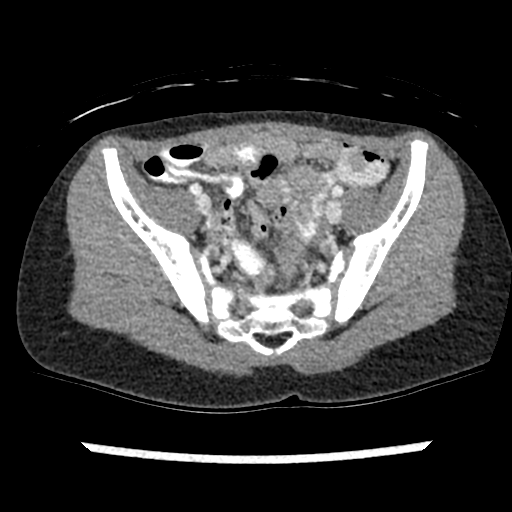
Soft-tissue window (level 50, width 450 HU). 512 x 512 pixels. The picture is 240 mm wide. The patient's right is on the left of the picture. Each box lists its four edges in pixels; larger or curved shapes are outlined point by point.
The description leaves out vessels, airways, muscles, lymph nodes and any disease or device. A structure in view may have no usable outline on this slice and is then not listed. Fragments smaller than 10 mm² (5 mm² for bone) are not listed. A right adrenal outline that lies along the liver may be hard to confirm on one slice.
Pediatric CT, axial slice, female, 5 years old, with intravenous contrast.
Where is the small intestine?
Outline (262, 131) (301, 142) (344, 141) (356, 144) (383, 155) (390, 164) (387, 177) (375, 186) (357, 188) (335, 183) (330, 188) (313, 252) (307, 263) (302, 262) (302, 245) (291, 232) (282, 230) (274, 237) (271, 251) (275, 280) (270, 287) (248, 281) (226, 251) (208, 242) (206, 223) (216, 200) (211, 187) (197, 180) (157, 183) (147, 178) (141, 169) (146, 156) (175, 143) (218, 144); about 41.1 cm² on this slice.
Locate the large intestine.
At left=273, top=232, right=301, bottom=284; about 2.4 cm² on this slice.
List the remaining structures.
- Skeleton: outline (104, 148) (116, 150) (126, 185) (142, 211) (159, 226) (182, 236) (189, 244) (189, 252) (204, 287) (208, 317) (206, 322) (198, 320) (182, 303) (156, 257) (115, 206) (107, 183) (102, 152); left=199, top=251, right=215, bottom=284; outline (215, 287) (232, 293) (227, 311) (228, 317) (233, 321) (240, 320) (258, 309) (249, 297) (284, 296) (303, 293) (308, 289) (328, 288) (331, 309) (329, 314) (322, 318) (327, 325) (321, 334) (299, 339) (279, 354) (276, 350) (292, 337) (294, 333) (291, 330) (281, 333) (255, 331) (251, 334) (252, 338) (273, 351) (268, 355) (263, 354) (245, 341) (230, 341) (218, 332) (221, 321) (213, 314) (211, 307) (211, 291) with a hole (302, 297) (314, 303) (314, 317) (300, 320) (288, 310) (292, 303); left=328, top=251, right=344, bottom=281; outline (414, 140) (427, 144) (425, 178) (418, 205) (390, 246) (359, 306) (345, 321) (339, 322) (335, 318) (338, 288) (355, 250) (353, 241) (359, 235) (377, 229) (394, 210) (405, 187) (411, 161) (411, 143)
- Outer skin contour: outline (240, 110) (309, 110) (410, 124) (440, 137) (467, 163) (486, 189) (510, 233) (510, 302) (494, 345) (484, 361) (461, 373) (371, 399) (341, 403) (290, 400) (237, 409) (203, 409) (149, 401) (67, 377) (43, 367) (31, 356) (17, 324) (19, 270) (35, 214) (68, 160) (92, 137) (112, 128) (196, 113)